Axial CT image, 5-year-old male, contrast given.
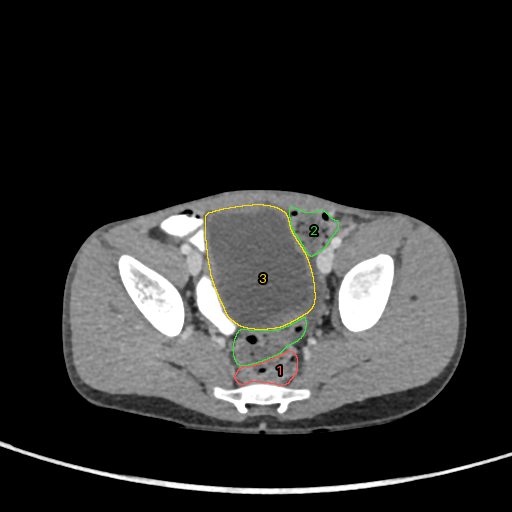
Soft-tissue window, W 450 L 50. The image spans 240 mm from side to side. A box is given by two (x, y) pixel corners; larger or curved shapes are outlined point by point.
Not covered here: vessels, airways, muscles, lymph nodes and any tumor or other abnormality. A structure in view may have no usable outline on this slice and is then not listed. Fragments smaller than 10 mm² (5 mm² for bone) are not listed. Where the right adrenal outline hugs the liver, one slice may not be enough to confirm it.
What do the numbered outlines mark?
1: rectum
2: large intestine
3: urinary bladder
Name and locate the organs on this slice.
| Label | Position |
|---|---|
| Small intestine | outline (185, 209) (194, 210) (203, 214) (203, 235) (205, 246) (204, 251) (183, 237) (165, 232) (160, 226) (160, 222) (162, 220) (173, 214) (177, 214); outline (205, 272) (209, 274) (211, 283) (224, 314) (237, 327) (233, 334) (229, 336) (224, 336) (216, 331) (199, 309) (196, 298) (196, 284) (199, 278); 5.3 cm² |
| Urinary bladder | outline (252, 204) (274, 206) (286, 213) (313, 276) (315, 299) (312, 308) (280, 327) (254, 329) (235, 323) (227, 316) (210, 275) (205, 215) (223, 208); 24.1 cm² |
| Large intestine | outline (303, 317) (305, 317) (306, 320) (303, 335) (297, 341) (288, 345) (280, 353) (248, 365) (239, 365) (236, 363) (232, 350) (234, 338) (238, 330) (275, 330) (287, 326); (289, 207)-(338, 256); 8.0 cm² |
| Rectum | (234, 351)-(297, 384); 3.1 cm² |
| Bones | outline (123, 255) (131, 256) (153, 270) (176, 289) (184, 309) (183, 324) (177, 335) (167, 336) (162, 333) (134, 303) (123, 284) (119, 271) (118, 262); outline (252, 384) (268, 384) (290, 390) (308, 390) (309, 395) (302, 399) (290, 401) (285, 410) (281, 413) (278, 411) (280, 406) (279, 402) (263, 404) (246, 402) (244, 407) (247, 410) (246, 412) (242, 413) (232, 402) (216, 397) (214, 394) (214, 388) (216, 387) (223, 390) (237, 390); outline (379, 254) (386, 254) (393, 261) (390, 292) (377, 321) (367, 329) (354, 332) (345, 326) (340, 316) (338, 303) (340, 286) (345, 275) (354, 266) |
| Skin surface | outline (248, 189) (298, 192) (349, 206) (405, 214) (425, 223) (444, 239) (459, 268) (466, 325) (459, 361) (435, 397) (405, 417) (378, 425) (317, 433) (256, 434) (191, 429) (160, 419) (105, 409) (92, 404) (78, 392) (64, 360) (62, 304) (68, 271) (86, 239) (99, 228) (118, 220) (217, 193) |